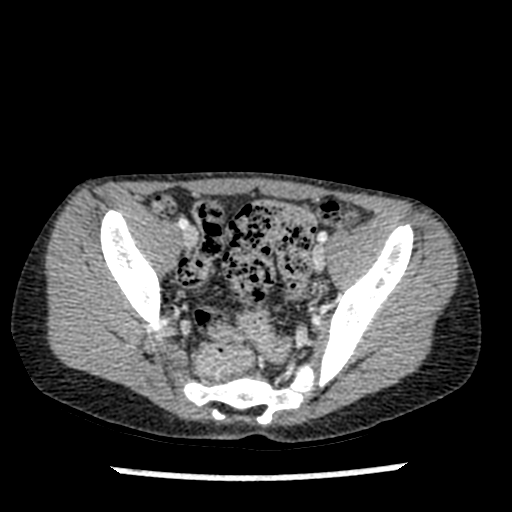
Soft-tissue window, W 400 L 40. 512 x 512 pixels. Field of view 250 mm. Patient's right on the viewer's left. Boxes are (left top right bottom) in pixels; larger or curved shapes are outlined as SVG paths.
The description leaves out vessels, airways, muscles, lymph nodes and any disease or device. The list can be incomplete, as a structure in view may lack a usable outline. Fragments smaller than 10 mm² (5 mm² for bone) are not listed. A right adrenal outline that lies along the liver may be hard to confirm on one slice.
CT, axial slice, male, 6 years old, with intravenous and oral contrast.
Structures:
| Label | Position |
|---|---|
| Large intestine | outline M159 189L180 190L194 198H265L295 205L333 198L365 212L354 223L321 229L316 234L311 253L314 299L295 322L294 357L285 366L213 383L202 382L195 376L191 367L194 324L174 281L173 271L178 258L198 244L199 234L193 223L177 217H164L150 209L149 198Z |
| Skeleton | outline M110 210L121 214L135 242L134 245L144 256L158 279L159 309L157 318L152 321L144 319L132 306L107 266L101 248V226L105 215Z; outline M305 366L312 371L313 379L311 387L300 393L302 401L296 408L276 410L272 413L270 421L264 424L257 419L268 408L266 403L238 408L223 401L210 399L201 405H197L184 392L186 384L191 382L211 387L244 378L265 382L275 391L283 390L290 387L298 372Z; (214 411 222 419); outline M407 224L412 232V247L404 273L380 304L381 307L376 310L353 353L337 373L321 386L319 381L322 359L329 339L331 319L339 303L337 299L373 266L392 232Z |
| Outer skin contour | outline M219 170L293 174L361 186L414 198L436 211L461 244L479 297L481 345L477 362L467 380L433 403L368 429L298 443L262 438L216 441L153 435L103 421L44 393L22 358L12 329L11 312L26 258L56 207L75 187L97 176Z |